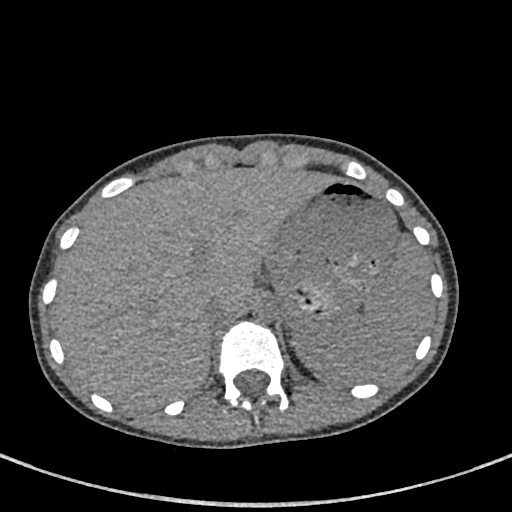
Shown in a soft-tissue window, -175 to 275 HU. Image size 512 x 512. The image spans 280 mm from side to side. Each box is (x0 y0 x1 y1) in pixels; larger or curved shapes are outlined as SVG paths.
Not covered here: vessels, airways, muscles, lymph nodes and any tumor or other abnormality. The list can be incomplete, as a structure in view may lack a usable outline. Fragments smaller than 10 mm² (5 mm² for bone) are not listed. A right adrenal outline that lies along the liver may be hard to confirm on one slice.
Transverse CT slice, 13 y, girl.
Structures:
- Spinal canal: (234 368 270 396)
- Liver: outline M230 167H275L328 172L336 176L295 203L273 224L241 308L223 320L214 331L211 365L199 386L173 400L145 406L120 403L101 395L73 369L57 330V292L74 244L100 211L138 186L171 176Z; 117.0 cm²
- Spleen: outline M403 232L410 234L425 253L432 297L428 325L411 358L397 373L376 382L342 385L317 376L295 354L293 332L339 324L365 312L390 275Z; 31.4 cm²
- Stomach: outline M339 178H348L369 187L393 210L399 225L393 260L378 292L357 315L330 324L293 326L280 309L264 263V250L275 225L288 211Z; 44.2 cm²
- Bones: (43 280 56 303); (50 340 63 363); (60 228 78 248); (91 394 111 411); outline M121 178L130 179L132 182L128 187L119 193L112 196L104 197L102 195L104 188L111 182Z; (165 401 183 415); outline M242 322H251L265 328L275 338L283 362L279 384L287 399V407L282 410L280 409L281 396L278 393L270 395L267 392L271 380L270 376L256 367L242 370L232 379L239 392L235 399L237 402L235 405L225 397V377L220 371L223 337L234 326Z; (347 162 365 179); (351 384 377 398); (386 190 403 205); (414 227 429 244); (416 336 430 358); (431 274 442 296)
- Skin surface: outline M268 133L316 136L359 148L401 177L432 212L449 243L458 286L453 333L439 367L418 391L381 417L355 429L316 439L202 449L136 437L84 416L70 406L47 380L38 362L30 327V285L52 226L99 178L140 154L198 138Z